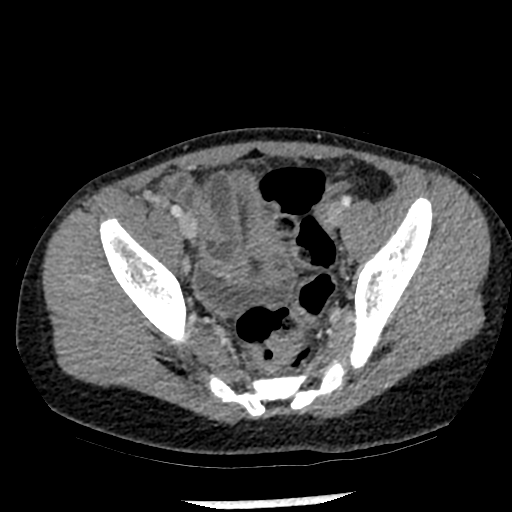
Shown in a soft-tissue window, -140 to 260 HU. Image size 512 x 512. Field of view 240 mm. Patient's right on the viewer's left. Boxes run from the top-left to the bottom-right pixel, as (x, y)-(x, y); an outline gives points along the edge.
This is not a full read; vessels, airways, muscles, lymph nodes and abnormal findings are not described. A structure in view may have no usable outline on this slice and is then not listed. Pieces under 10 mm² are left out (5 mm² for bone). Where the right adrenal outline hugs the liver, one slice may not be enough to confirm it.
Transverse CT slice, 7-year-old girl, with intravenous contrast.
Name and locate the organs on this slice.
Small intestine: outline (219, 169) (245, 169) (253, 173) (257, 196) (271, 211) (273, 225) (298, 273) (295, 289) (286, 302) (276, 306) (252, 303) (226, 320) (207, 311) (193, 292) (198, 220) (192, 212) (166, 196) (159, 186) (162, 176) (169, 172) (188, 172) (199, 182). Large intestine at outline (292, 165) (320, 167) (327, 174) (332, 193) (321, 216) (338, 240) (339, 292) (314, 333) (282, 369) (276, 375) (257, 375) (246, 368) (236, 343) (236, 316) (254, 304) (272, 307) (287, 304) (298, 287) (300, 272) (276, 227) (274, 212) (258, 195) (256, 180) (269, 168). Rectum at outline (310, 340) (314, 345) (314, 352) (304, 367) (298, 373) (290, 375) (281, 375) (283, 369) (295, 353). Skeleton: outline (113, 218) (177, 280) (185, 306) (183, 340) (177, 341) (156, 327) (115, 278) (100, 236) (101, 224); outline (335, 361) (344, 372) (341, 376) (341, 383) (330, 392) (317, 395) (307, 405) (298, 409) (294, 409) (291, 406) (295, 397) (292, 394) (285, 398) (261, 399) (259, 402) (263, 406) (264, 411) (259, 415) (252, 415) (238, 402) (223, 401) (212, 391) (210, 386) (210, 381) (214, 377) (222, 381) (236, 395) (254, 394) (256, 392) (253, 385) (255, 381) (305, 376) (296, 390) (298, 392) (318, 390) (326, 372); outline (420, 197) (430, 203) (432, 214) (424, 252) (366, 360) (359, 367) (354, 367) (350, 354) (356, 334) (355, 292) (359, 273) (389, 241) (412, 204). The outer skin contour is at outline (265, 126) (305, 127) (340, 133) (434, 160) (467, 180) (510, 227) (510, 301) (487, 362) (464, 402) (445, 424) (427, 434) (390, 445) (335, 454) (300, 452) (212, 456) (178, 453) (113, 437) (60, 414) (36, 385) (16, 338) (22, 277) (44, 229) (80, 187) (104, 172) (191, 138).